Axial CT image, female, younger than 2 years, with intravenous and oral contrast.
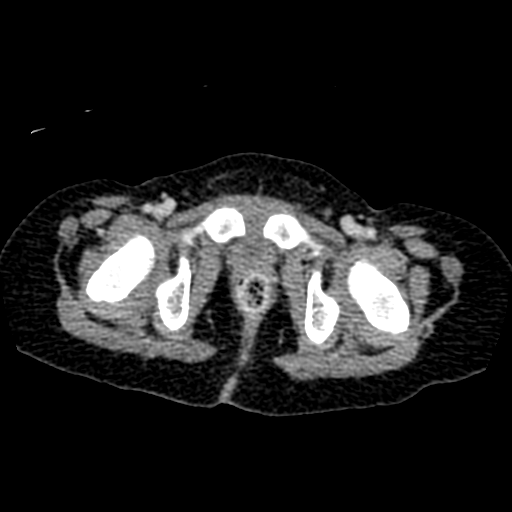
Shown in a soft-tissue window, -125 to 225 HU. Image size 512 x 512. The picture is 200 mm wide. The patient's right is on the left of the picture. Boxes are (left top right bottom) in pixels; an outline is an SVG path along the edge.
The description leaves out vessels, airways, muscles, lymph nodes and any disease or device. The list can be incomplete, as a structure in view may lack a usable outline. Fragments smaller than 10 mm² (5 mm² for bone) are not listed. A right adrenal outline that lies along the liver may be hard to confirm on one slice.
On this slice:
Urinary bladder at (230 235 275 266). Rectum at (234 272 271 315). The right proximal femur is at outline M138 235L145 237L151 245L153 261L150 268L122 298L112 301L91 298L87 292V287L94 273L108 258Z. Left proximal femur at outline M360 260L369 262L398 291L408 312L405 329L392 332L376 326L350 293L348 276L353 265Z. Other bones: (156 257 190 330); (202 208 244 242); (263 214 308 248); (304 272 339 343). The skin surface is at outline M244 152L278 155L313 164L372 202L410 203L442 210L475 224L494 239L510 255L506 302H510V306L484 365L466 378L431 387L390 405L307 415L267 416L229 407L190 406L107 385L46 365L21 348L1 306L5 302L0 249L1 240L36 204L76 183L97 179L145 180Z.